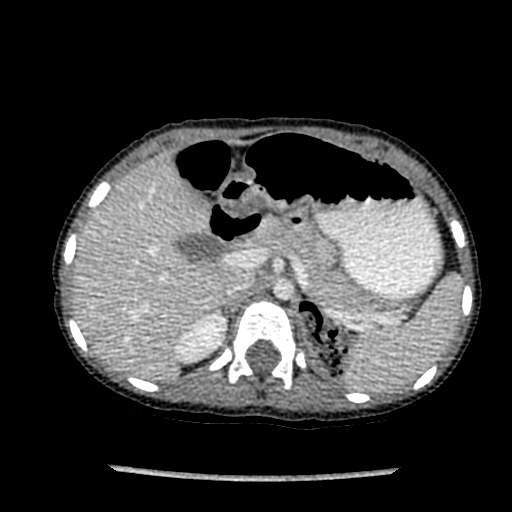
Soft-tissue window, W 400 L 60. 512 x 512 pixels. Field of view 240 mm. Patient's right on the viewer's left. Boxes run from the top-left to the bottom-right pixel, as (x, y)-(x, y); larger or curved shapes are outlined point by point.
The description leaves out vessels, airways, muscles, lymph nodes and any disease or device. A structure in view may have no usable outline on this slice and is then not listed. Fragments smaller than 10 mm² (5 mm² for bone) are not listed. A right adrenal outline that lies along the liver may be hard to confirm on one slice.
Axial CT, 3 y, girl, with intravenous and oral contrast.
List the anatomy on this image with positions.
Spinal canal: outline (260, 340) (269, 340) (280, 353) (280, 360) (277, 365) (266, 375) (263, 376) (254, 374) (248, 366) (244, 357) (244, 353) (247, 348) (254, 342)
Liver: outline (177, 144) (180, 145) (173, 154) (173, 168) (205, 199) (209, 216) (204, 227) (175, 239) (173, 250) (192, 264) (230, 272) (256, 273) (252, 285) (240, 299) (211, 312) (177, 335) (172, 355) (181, 366) (179, 376) (168, 380) (122, 378) (109, 373) (97, 362) (74, 315) (72, 282) (76, 240) (95, 208) (125, 173)
Gallbladder: outline (198, 234) (207, 234) (214, 236) (230, 246) (231, 250) (217, 261) (212, 263) (195, 262) (184, 255) (178, 249) (176, 243) (182, 238)
Spleen: outline (452, 272) (461, 280) (461, 321) (446, 356) (425, 369) (402, 392) (369, 393) (347, 388) (343, 377) (360, 324) (367, 319) (390, 325) (406, 324)
Stomach: outline (282, 130) (315, 134) (379, 156) (414, 180) (432, 212) (442, 245) (441, 269) (423, 294) (400, 302) (365, 289) (343, 267) (340, 251) (318, 228) (305, 202) (274, 208) (255, 193) (235, 204) (221, 199) (223, 185) (241, 169) (246, 150) (257, 139)
Pancreas: outline (272, 229) (288, 230) (310, 236) (315, 243) (315, 255) (324, 266) (333, 272) (345, 274) (354, 284) (376, 296) (401, 304) (405, 309) (404, 312) (395, 315) (369, 306) (347, 309) (316, 302) (307, 293) (308, 267) (306, 260) (287, 242) (269, 236) (267, 232)
Duodenum: outline (217, 201) (229, 210) (246, 210) (258, 207) (264, 212) (266, 216) (266, 222) (262, 228) (238, 239) (229, 240) (220, 237) (211, 231) (212, 207)
Small intestine: outline (300, 205) (305, 207) (314, 229) (334, 248) (336, 252) (336, 263) (334, 267) (329, 267) (322, 261) (316, 237) (311, 232) (298, 227) (282, 225) (280, 223) (280, 214)
Large intestine: outline (208, 137) (227, 140) (232, 147) (235, 157) (233, 167) (215, 193) (207, 192) (192, 184) (180, 173) (176, 165) (176, 155) (183, 146); outline (298, 296) (310, 301) (333, 322) (354, 330) (343, 371) (336, 383) (324, 376) (306, 355) (295, 312) (294, 301)
Right kidney: outline (215, 312) (221, 312) (226, 319) (227, 327) (223, 341) (209, 355) (192, 363) (181, 363) (174, 354) (174, 345) (178, 337) (185, 330)
Skeleton: (64, 235)-(75, 263); (69, 320)-(86, 349); (89, 182)-(109, 206); (130, 379)-(157, 391); (210, 348)-(231, 370); outline (261, 301) (269, 302) (281, 308) (289, 321) (295, 349) (291, 361) (291, 385) (287, 389) (284, 387) (284, 380) (272, 373) (281, 360) (281, 352) (270, 339) (258, 338) (246, 349) (244, 359) (251, 370) (249, 375) (241, 374) (232, 383) (229, 379) (230, 366) (236, 356) (234, 341) (240, 320) (246, 308); (296, 352)-(305, 367); (347, 393)-(368, 402); (414, 367)-(436, 389); (451, 221)-(464, 246); (462, 286)-(471, 314)
Outer skin contour: outline (208, 118) (307, 118) (360, 124) (402, 140) (439, 172) (457, 198) (471, 228) (480, 270) (481, 300) (471, 339) (454, 369) (438, 387) (409, 405) (380, 415) (341, 421) (284, 421) (147, 407) (112, 391) (80, 364) (64, 339) (54, 308) (53, 255) (66, 216) (95, 173) (125, 146) (160, 126)